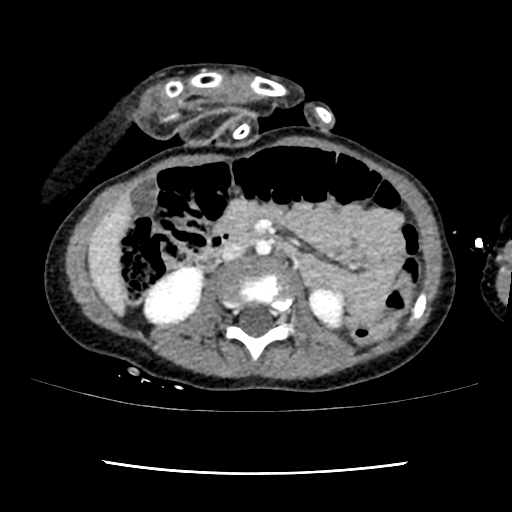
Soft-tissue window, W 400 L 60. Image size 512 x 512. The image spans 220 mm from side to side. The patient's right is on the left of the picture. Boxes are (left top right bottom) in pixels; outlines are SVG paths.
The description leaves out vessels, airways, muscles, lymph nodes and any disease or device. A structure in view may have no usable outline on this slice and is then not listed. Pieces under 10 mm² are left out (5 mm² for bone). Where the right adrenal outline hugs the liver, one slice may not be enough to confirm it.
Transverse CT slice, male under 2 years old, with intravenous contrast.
Outlined structures:
| Structure | Location |
|---|---|
| Spinal canal | (238 306 272 338) |
| Liver | outline M124 194L127 195L129 216L116 247L123 298V314L120 316L104 300L94 285L89 263V243L104 217Z |
| Gallbladder | (128 174 157 214) |
| Duodenum | (230 232 263 246) |
| Small intestine | outline M237 199L280 208L329 202L339 206L372 205L399 213L402 220L397 229L404 249L394 282L381 301V317L372 324L346 327L343 324L346 309L344 293L328 286L309 288L296 259L279 244L285 242L326 262L339 264L266 217L254 220L251 229L234 232L221 250L219 265L210 272L205 271L197 262L229 206Z |
| Large intestine | outline M277 143L312 145L349 153L388 178L406 200L419 229L421 274L407 315L384 341L363 346L350 335L355 327L371 326L382 318V302L396 281L405 251L399 230L404 216L371 203L341 205L329 200L283 207L235 198L227 206L197 259L160 277L148 289L138 307L127 305L118 244L133 215L149 216L154 212L158 198V173L177 164L245 156Z |
| Right kidney | outline M186 266H196L203 272L199 302L195 309L184 319L170 324L161 325L148 320L144 314V304L150 290L166 276Z |
| Left kidney | (309 288 344 328) |
| Skeleton | (166 82 181 96); (192 74 221 87); outline M281 325H285L289 328L288 333L283 338L268 343L256 357H254L251 354L243 342L238 339L229 337L227 335V331L229 328L236 327L249 336L258 338L273 328Z; (234 125 248 138); outline M266 276H272L275 279L278 289L275 297L279 300L288 299L290 301V304L286 309L279 310L269 302L260 301L256 299H248L243 294V288L248 282H254Z; (252 78 282 95); (318 110 329 121); (414 296 425 316) |
| Outer skin contour | outline M196 62L251 66L292 82L331 115L345 138L402 168L431 195L453 254L455 291L437 332L406 363L374 379L319 393L270 389L210 391L152 377L123 357L95 353L77 343L60 326L44 285L46 258L58 224L96 186L162 152L169 142L151 138L132 126L80 185L51 205L45 204L39 193L46 174L79 136L143 79L170 66Z; (482 230 510 306) |